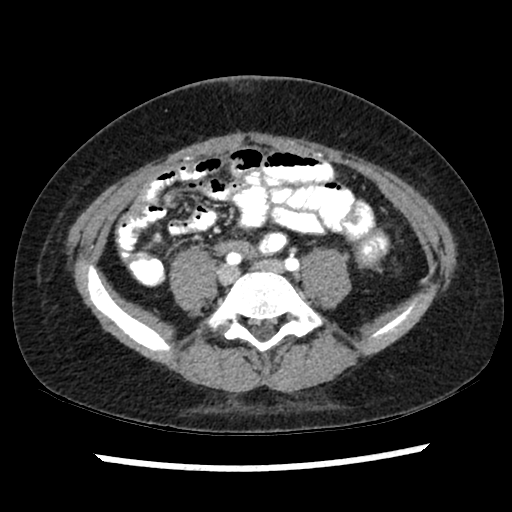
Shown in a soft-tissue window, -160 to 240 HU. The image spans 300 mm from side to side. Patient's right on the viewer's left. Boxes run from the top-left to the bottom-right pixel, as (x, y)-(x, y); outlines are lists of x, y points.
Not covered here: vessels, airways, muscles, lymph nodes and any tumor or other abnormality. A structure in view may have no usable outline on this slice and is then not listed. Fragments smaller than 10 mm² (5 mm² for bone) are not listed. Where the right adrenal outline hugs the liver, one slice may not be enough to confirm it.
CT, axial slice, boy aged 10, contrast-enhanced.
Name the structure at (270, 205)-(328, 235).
Large intestine.
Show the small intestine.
Outline (247, 144) (287, 150) (329, 162) (336, 178) (373, 210) (377, 224) (391, 240) (392, 248) (388, 255) (374, 269) (361, 267) (347, 241) (331, 231) (316, 211) (297, 209) (279, 202) (267, 209) (268, 221) (264, 228) (237, 229) (234, 224) (239, 210) (235, 204) (207, 199) (176, 182) (161, 194) (160, 201) (168, 209) (167, 214) (141, 232) (134, 248) (155, 254) (164, 265) (166, 279) (153, 288) (138, 283) (125, 269) (114, 245) (113, 229) (118, 217) (158, 171) (178, 162) (220, 154); outline (198, 202) (203, 202) (216, 213) (217, 220) (215, 223) (209, 228) (197, 233) (186, 235) (171, 235) (166, 230) (167, 222) (170, 219) (188, 217) (192, 213); outline (269, 231) (284, 232) (287, 236) (287, 243) (285, 246) (273, 255) (245, 259) (235, 250) (219, 256) (216, 256) (213, 252) (214, 244) (222, 240) (233, 238) (246, 240) (252, 244) (256, 244).
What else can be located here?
- Bones: outline (91, 266) (95, 270) (101, 284) (114, 303) (129, 316) (153, 330) (168, 346) (168, 349) (151, 349) (137, 342) (110, 317) (97, 308) (91, 299) (88, 289) (88, 272); outline (252, 272) (273, 272) (283, 277) (319, 318) (320, 323) (301, 336) (288, 333) (264, 350) (240, 337) (228, 339) (224, 334) (233, 321) (226, 318) (214, 326) (210, 320) (236, 281) with a hole (286, 311) (297, 315) (299, 320) (287, 323) (266, 342) (259, 342) (235, 319) (237, 313) (259, 319) (270, 318); outline (410, 307) (411, 308) (409, 312) (399, 323) (385, 332) (374, 335) (380, 329) (401, 315)
- Skin surface: outline (248, 74) (304, 78) (335, 86) (368, 100) (426, 140) (455, 170) (472, 194) (495, 248) (503, 291) (503, 313) (485, 365) (454, 394) (401, 417) (344, 429) (282, 435) (206, 435) (139, 425) (89, 411) (50, 391) (28, 367) (14, 330) (14, 265) (26, 219) (51, 177) (87, 140) (132, 108) (186, 84)